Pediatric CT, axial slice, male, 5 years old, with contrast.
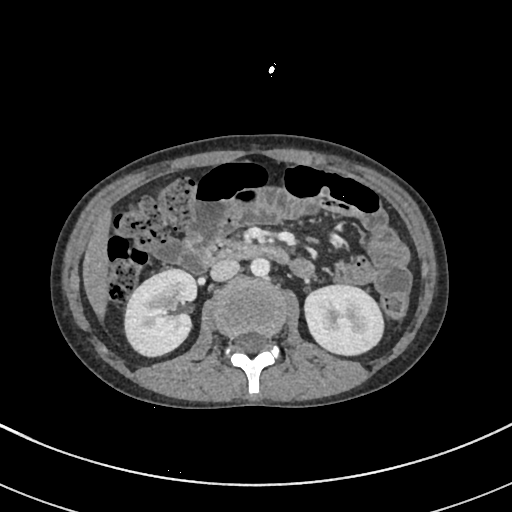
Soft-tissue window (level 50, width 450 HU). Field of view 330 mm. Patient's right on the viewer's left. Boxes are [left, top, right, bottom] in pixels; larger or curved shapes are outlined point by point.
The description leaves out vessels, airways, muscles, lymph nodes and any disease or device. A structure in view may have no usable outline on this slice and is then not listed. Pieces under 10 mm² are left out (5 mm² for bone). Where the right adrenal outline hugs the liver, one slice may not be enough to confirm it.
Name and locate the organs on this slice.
- Liver: outline 108,210 110,216 109,226 104,245 106,259 106,301 105,311 101,318 94,310 88,297 84,282 83,266 92,234 98,222
- Large intestine: outline 181,176 191,176 196,181 191,195 194,211 192,221 181,232 171,227 168,229 167,241 148,253 149,260 140,268 137,283 124,302 109,300 107,288 110,267 106,243 114,230 112,221 115,215 126,212 128,204 133,204 139,195 147,194 155,198; [380, 295, 408, 319]
- Right kidney: outline 169,269 181,269 190,274 195,281 195,298 179,301 165,312 168,315 187,314 191,322 189,332 184,340 170,351 155,356 143,355 127,339 124,325 126,307 133,292 144,281
- Small intestine: outline 236,160 263,165 268,171 268,185 272,187 282,185 284,168 290,164 315,166 371,187 379,195 391,227 409,251 407,267 412,275 409,293 382,294 373,283 363,285 334,281 335,263 351,263 359,255 371,260 362,245 369,230 356,216 328,210 276,225 253,224 235,228 205,249 201,257 207,270 202,274 155,257 154,251 166,245 171,238 181,239 194,222 196,208 193,195 204,174 219,163; [289, 257, 314, 277]
- Duodenum: outline 220,240 226,240 246,245 277,246 286,252 289,259 286,263 281,263 267,257 253,257 248,259 224,257 212,264 206,264 203,258 205,252 212,244
- Left kidney: outline 329,285 353,286 368,294 376,303 383,325 381,336 373,347 361,353 340,354 326,349 313,337 306,321 305,301 314,290
- Skeleton: outline 274,346 278,349 278,353 277,356 274,358 274,362 262,368 258,379 258,391 256,393 250,393 248,377 239,366 235,366 232,363 232,355 235,353 242,353 249,359 253,360 263,351 270,352
- Outer skin contour: outline 236,134 290,134 351,148 401,178 429,207 445,247 449,281 447,305 430,345 392,382 358,397 310,407 171,407 136,399 115,389 87,367 66,341 52,306 50,272 62,227 80,199 107,176 143,156 188,142